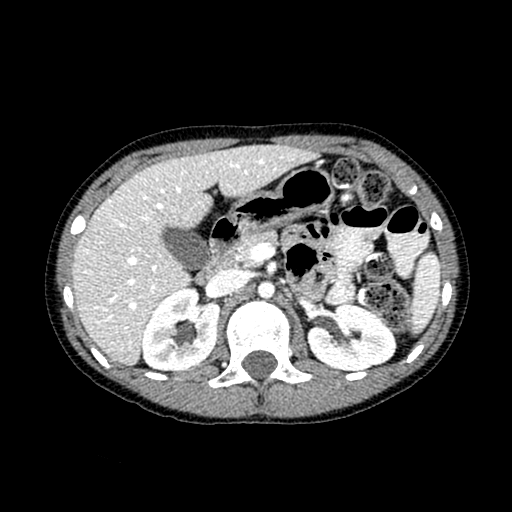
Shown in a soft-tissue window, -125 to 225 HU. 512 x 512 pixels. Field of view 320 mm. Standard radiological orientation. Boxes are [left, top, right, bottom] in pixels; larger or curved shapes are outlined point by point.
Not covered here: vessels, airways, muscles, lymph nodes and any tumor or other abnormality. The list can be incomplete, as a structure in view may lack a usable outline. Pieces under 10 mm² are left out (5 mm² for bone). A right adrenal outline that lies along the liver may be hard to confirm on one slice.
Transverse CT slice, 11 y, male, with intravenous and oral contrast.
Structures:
| Organ or tissue | Where |
|---|---|
| Liver | outline 251,145 291,146 319,156 290,167 238,197 225,195 219,182 206,187 202,191 211,197 211,205 195,226 189,229 165,226 160,232 161,243 188,274 189,283 169,292 155,305 141,331 137,360 125,365 113,359 86,329 73,280 74,251 92,215 116,189 153,164 |
| Right kidney | outline 193,288 198,294 195,304 197,306 209,303 218,306 215,339 209,353 201,361 187,368 168,370 152,367 143,354 143,335 148,321 163,299 178,290 |
| Gallbladder | outline 170,228 197,234 207,246 209,253 209,263 206,266 198,269 188,269 181,264 171,254 164,244 164,232 |
| Duodenum | outline 221,215 224,215 240,226 243,230 243,234 232,249 224,264 218,268 203,285 200,285 194,281 194,276 200,270 205,269 210,264 210,235 215,221 |
| Pancreas | outline 270,228 273,228 276,231 277,245 271,241 256,242 251,247 250,253 246,261 251,266 250,269 226,267 226,264 233,251 244,238 244,232 246,230 257,231 266,230 |
| Stomach | outline 309,166 321,168 331,177 334,196 328,205 268,228 243,225 228,216 230,208 244,196 256,191 273,190 289,173 |
| Spinal canal | outline 257,352 270,354 275,359 276,362 274,368 268,375 259,378 252,375 244,364 248,356 |
| Small intestine | outline 339,190 352,190 366,212 384,205 389,211 402,204 415,205 419,216 429,226 430,240 417,256 411,275 401,279 382,233 373,242 373,250 355,271 354,301 328,305 292,291 285,277 280,238 286,227 310,222 327,212 |
| Left kidney | outline 346,305 356,305 368,311 393,334 395,350 384,362 362,370 344,370 325,364 312,351 307,336 315,326 328,330 340,346 346,343 347,338 336,318 337,308 |
| Large intestine | outline 342,156 358,160 360,165 365,169 375,168 385,172 389,176 391,188 385,202 373,209 366,210 354,187 352,186 346,189 338,189 335,187 332,179 332,171 336,160; outline 374,252 384,252 389,256 395,271 393,280 409,297 409,329 406,333 394,333 380,317 358,299 360,289 367,280 363,268 364,261 368,255 |
| Spleen | outline 427,252 433,252 439,260 439,296 433,314 421,332 412,339 411,318 416,267 420,257 |
| Bones | [63, 286, 73, 307]; [71, 216, 85, 234]; [91, 348, 109, 367]; [146, 372, 166, 380]; outline 255,301 264,301 283,312 289,327 287,335 289,362 297,370 311,377 294,383 272,378 270,375 277,367 278,361 270,351 256,349 245,355 240,362 250,379 227,386 212,387 209,381 218,377 230,363 231,351 227,336 230,318 240,307; [346, 371, 365, 380]; [406, 345, 423, 362]; [430, 213, 442, 229]; [442, 282, 451, 305] |
| Skin surface | outline 297,122 352,124 383,136 414,160 448,200 465,243 469,295 459,329 442,358 422,378 386,401 348,417 319,423 187,423 147,411 96,384 72,362 60,344 48,316 44,293 50,242 58,219 72,195 114,153 155,132 208,124 262,126 |